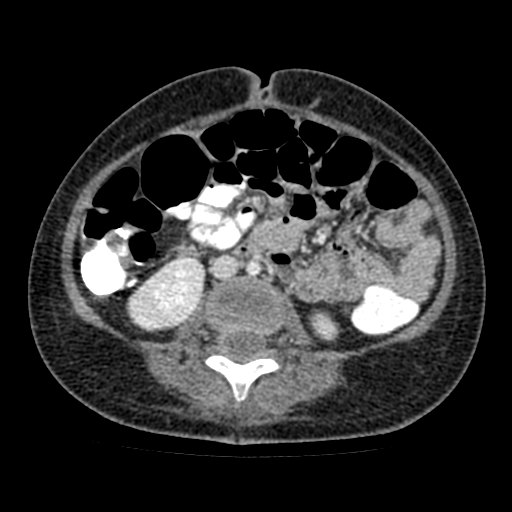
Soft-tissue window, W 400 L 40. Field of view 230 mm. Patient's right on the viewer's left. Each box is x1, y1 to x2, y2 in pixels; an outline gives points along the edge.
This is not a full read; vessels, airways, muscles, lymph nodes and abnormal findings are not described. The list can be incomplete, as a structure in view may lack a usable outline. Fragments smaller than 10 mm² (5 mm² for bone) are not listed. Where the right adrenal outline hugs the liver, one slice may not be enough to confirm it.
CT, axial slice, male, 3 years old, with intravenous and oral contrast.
Anatomy:
Small intestine: outline [256, 105, 272, 106, 337, 126, 368, 141, 379, 159, 393, 160, 411, 175, 431, 209, 424, 230, 436, 235, 440, 245, 437, 279, 427, 298, 420, 302, 398, 293, 385, 283, 372, 281, 363, 288, 357, 301, 311, 303, 285, 291, 268, 269, 255, 259, 238, 258, 219, 250, 205, 260, 180, 256, 165, 263, 162, 261, 167, 220, 186, 223, 190, 219, 208, 183, 212, 166, 216, 162, 229, 162, 238, 152, 230, 117, 241, 109]. The large intestine is at outline [218, 121, 229, 126, 235, 154, 228, 160, 216, 160, 211, 165, 203, 190, 187, 206, 191, 207, 188, 219, 181, 220, 163, 211, 158, 249, 139, 269, 136, 282, 109, 295, 92, 293, 80, 275, 79, 233, 86, 208, 97, 188, 122, 165, 131, 164, 139, 172, 140, 156, 155, 139, 171, 133, 197, 132]; outline [375, 283, 386, 286, 400, 296, 414, 300, 419, 305, 416, 317, 409, 323, 381, 335, 368, 335, 359, 331, 351, 321, 351, 314, 356, 305, 362, 301, 365, 289]. The right kidney is at outline [182, 258, 198, 260, 204, 268, 203, 291, 193, 312, 182, 322, 167, 329, 146, 330, 136, 326, 128, 313, 129, 297, 163, 266]. The left kidney is at outline [316, 311, 323, 312, 332, 319, 339, 333, 337, 338, 332, 340, 325, 340, 320, 337, 310, 326, 307, 321, 307, 317, 310, 313]. Bones at outline [211, 356, 223, 356, 235, 364, 240, 365, 257, 359, 269, 358, 272, 359, 278, 366, 272, 371, 260, 374, 249, 385, 244, 397, 242, 399, 237, 399, 232, 385, 228, 379, 221, 372, 210, 367, 206, 363, 206, 360]. The skin surface is at outline [219, 67, 241, 68, 261, 75, 287, 69, 309, 69, 347, 80, 374, 94, 411, 122, 435, 147, 456, 178, 471, 210, 483, 255, 483, 322, 475, 351, 461, 379, 437, 406, 409, 425, 382, 435, 357, 439, 255, 446, 159, 435, 116, 423, 93, 411, 71, 395, 44, 363, 30, 326, 28, 274, 36, 235, 54, 193, 83, 151, 124, 111, 174, 80].